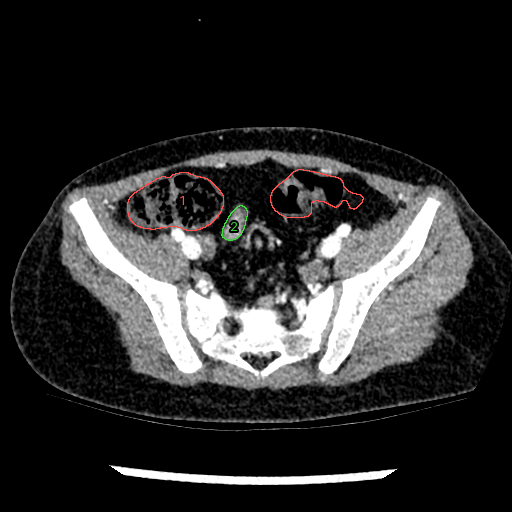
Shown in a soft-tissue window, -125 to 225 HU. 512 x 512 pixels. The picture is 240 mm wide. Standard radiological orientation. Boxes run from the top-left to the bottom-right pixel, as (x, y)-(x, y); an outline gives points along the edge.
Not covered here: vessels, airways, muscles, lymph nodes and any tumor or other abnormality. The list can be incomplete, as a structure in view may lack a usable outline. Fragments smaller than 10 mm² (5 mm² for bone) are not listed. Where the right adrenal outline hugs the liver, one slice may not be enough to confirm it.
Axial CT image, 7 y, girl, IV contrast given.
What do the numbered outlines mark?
1: large intestine
2: small intestine
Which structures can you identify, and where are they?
Large intestine: outline (179, 172) (207, 178) (220, 190) (223, 195) (223, 206) (218, 216) (210, 224) (196, 230) (176, 226) (150, 229) (135, 225) (127, 212) (129, 197) (156, 178) (169, 177); outline (297, 169) (340, 178) (349, 191) (363, 197) (362, 202) (353, 209) (349, 207) (345, 200) (336, 207) (316, 200) (311, 203) (311, 213) (308, 216) (285, 217) (279, 214) (271, 205) (271, 192)
Small intestine: (221, 205)-(247, 240)
Skeleton: outline (81, 199) (87, 202) (112, 245) (132, 265) (176, 290) (181, 324) (200, 362) (196, 370) (185, 372) (177, 366) (166, 349) (143, 298) (91, 251) (70, 210) (72, 204); outline (328, 288) (333, 290) (334, 299) (319, 347) (308, 356) (286, 363) (266, 375) (261, 372) (280, 355) (276, 350) (243, 352) (241, 358) (251, 369) (242, 368) (205, 352) (201, 342) (190, 332) (186, 319) (186, 296) (193, 292) (222, 307) (228, 332) (240, 329) (237, 315) (246, 310) (269, 310) (279, 326) (286, 332) (294, 332) (302, 326) (310, 302); outline (430, 198) (436, 200) (438, 206) (421, 251) (372, 302) (347, 355) (331, 372) (324, 372) (320, 363) (327, 350) (343, 283) (367, 271) (388, 254)
Outer skin contour: outline (252, 126) (331, 130) (376, 142) (417, 158) (444, 174) (483, 220) (510, 245) (510, 301) (487, 362) (468, 390) (444, 399) (316, 421) (202, 423) (147, 417) (85, 401) (55, 388) (31, 367) (12, 328) (12, 282) (26, 244) (62, 189) (86, 170) (142, 146) (204, 131)